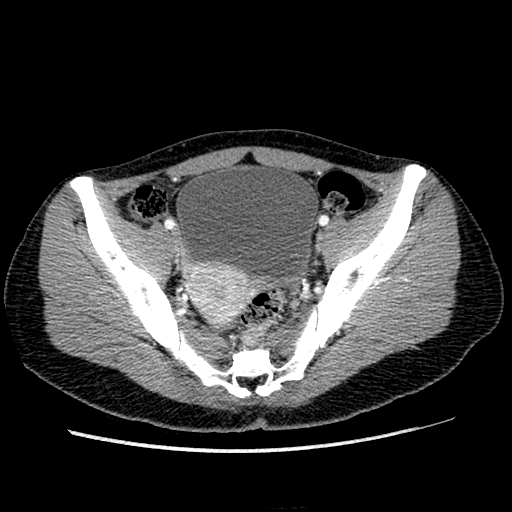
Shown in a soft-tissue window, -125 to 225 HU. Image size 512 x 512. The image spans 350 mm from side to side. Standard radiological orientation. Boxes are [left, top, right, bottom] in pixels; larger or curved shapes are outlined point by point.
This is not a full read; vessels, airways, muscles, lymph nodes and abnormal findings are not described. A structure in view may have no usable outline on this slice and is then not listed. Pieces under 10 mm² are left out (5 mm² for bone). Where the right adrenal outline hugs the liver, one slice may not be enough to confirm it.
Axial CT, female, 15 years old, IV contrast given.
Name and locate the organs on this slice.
Large intestine: [127, 184, 168, 220]; [316, 169, 367, 213]; 14.3 cm²
Urinary bladder: outline 246,165 285,170 303,179 315,192 317,204 310,228 307,267 297,279 259,282 223,261 194,265 189,259 178,216 177,202 181,190 204,174; 61.3 cm²
Uterus and cervix: outline 207,264 229,266 243,274 248,281 248,293 245,301 234,318 223,325 214,326 206,322 196,310 188,292 188,279 191,271; 13.7 cm²
Rectum: [240, 286, 284, 346]; 8.4 cm²
Bones: outline 413,164 422,167 425,175 416,188 410,221 400,244 379,266 350,306 341,325 322,347 318,346 313,352 303,376 282,381 278,389 265,396 258,394 256,389 266,383 266,373 235,377 237,385 250,393 243,397 230,393 221,384 205,385 183,360 176,358 168,347 146,330 115,276 95,250 87,231 82,203 70,184 79,177 91,179 116,242 134,265 156,280 170,304 178,332 196,355 214,369 226,372 233,364 233,355 244,350 266,350 269,362 282,366 292,358 312,312 318,310 335,267 364,250 381,231 403,183 405,169
Skin surface: outline 268,128 306,132 374,154 409,158 430,166 444,177 478,223 499,269 503,307 493,330 447,377 425,391 339,425 293,433 252,431 182,435 143,423 115,419 89,409 36,376 24,362 16,344 2,297 2,285 30,221 54,187 78,172 121,164 202,134